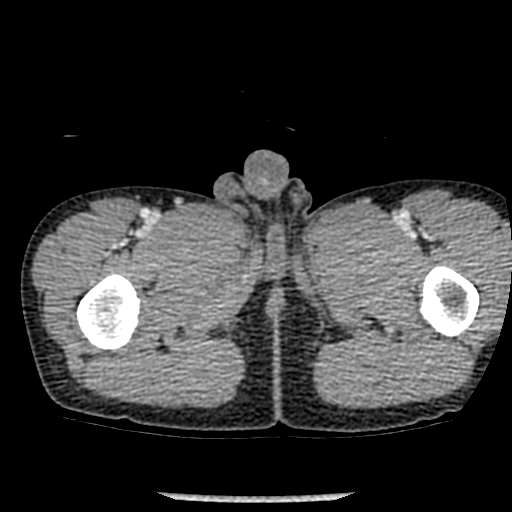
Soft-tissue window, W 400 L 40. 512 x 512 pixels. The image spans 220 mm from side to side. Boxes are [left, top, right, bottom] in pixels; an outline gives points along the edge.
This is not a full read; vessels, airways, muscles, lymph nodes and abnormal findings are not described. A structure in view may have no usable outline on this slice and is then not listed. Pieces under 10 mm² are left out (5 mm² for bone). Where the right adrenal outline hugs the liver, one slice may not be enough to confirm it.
Axial CT image, male, 5 years old, IV and oral contrast given.
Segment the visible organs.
[{"structure": "gonad (testis)", "location": ["[214, 173, 241, 201]"]},
{"structure": "bones", "location": ["outline 112,274 124,277 131,284 139,299 138,321 129,339 123,345 113,349 94,345 82,331 77,319 77,309 81,300 92,288", "outline 437,266 448,267 459,274 475,288 478,294 478,305 473,320 468,328 457,335 446,335 437,331 420,311 425,277"]},
{"structure": "skin surface", "location": ["outline 264,151 281,157 306,188 321,199 377,184 420,178 472,182 491,189 502,198 510,209 510,306 489,359 467,398 456,409 440,417 375,433 291,428 239,432 175,430 93,417 57,403 45,389 34,363 20,293 25,251 44,216 69,198 105,188 158,186 204,190 252,155"]}]